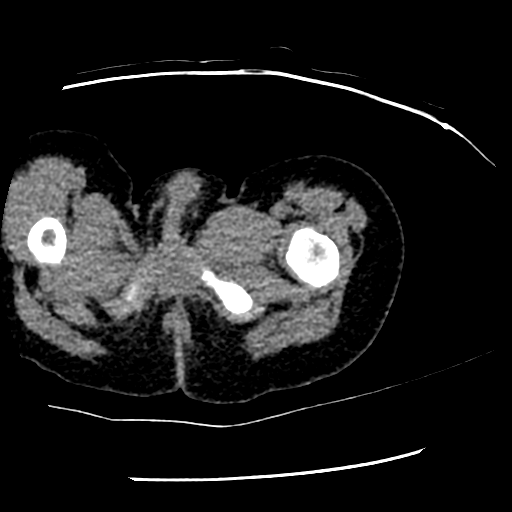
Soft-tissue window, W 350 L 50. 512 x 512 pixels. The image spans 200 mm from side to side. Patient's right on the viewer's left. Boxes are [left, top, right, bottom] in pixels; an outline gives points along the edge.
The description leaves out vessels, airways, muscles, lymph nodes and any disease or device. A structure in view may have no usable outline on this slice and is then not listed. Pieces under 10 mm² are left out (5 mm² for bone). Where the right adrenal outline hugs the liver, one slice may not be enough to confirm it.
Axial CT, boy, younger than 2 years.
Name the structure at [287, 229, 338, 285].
Left proximal femur.
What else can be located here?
- Other bones: [27, 217, 66, 263]; outline 205,270 211,272 218,280 231,282 241,287 251,298 252,304 250,308 241,313 234,313 229,310 224,305 223,301 215,289 208,284 206,280 202,278 202,275
- Skin surface: outline 57,129 77,130 103,142 131,177 132,197 136,201 156,178 184,168 219,177 225,182 227,193 234,196 245,178 287,158 321,154 359,166 387,193 403,234 403,265 399,283 377,335 352,363 324,379 239,403 208,403 180,395 134,397 110,393 77,385 39,367 20,349 8,317 1,308 5,304 0,271 5,205 1,200 29,142 42,132